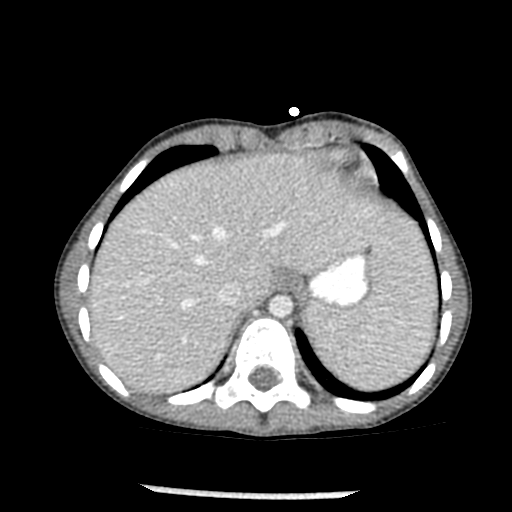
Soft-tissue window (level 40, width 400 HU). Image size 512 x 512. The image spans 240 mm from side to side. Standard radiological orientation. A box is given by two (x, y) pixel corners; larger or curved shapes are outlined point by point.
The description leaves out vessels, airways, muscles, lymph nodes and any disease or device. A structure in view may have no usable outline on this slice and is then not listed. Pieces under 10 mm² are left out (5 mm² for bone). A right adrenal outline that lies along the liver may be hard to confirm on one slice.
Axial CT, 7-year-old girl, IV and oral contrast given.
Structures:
[{"structure": "spinal canal", "location": ["(250, 365)-(277, 392)"]},
{"structure": "right lung", "location": ["outline (175, 146) (211, 146) (216, 150) (216, 152) (202, 159) (180, 165) (166, 172) (132, 196) (116, 211) (116, 207) (123, 195) (145, 168) (159, 154)"], "area": "3.7 cm²"},
{"structure": "left lung", "location": ["outline (298, 330) (303, 333) (313, 353) (320, 363) (337, 380) (351, 389) (357, 395) (356, 396) (345, 397) (337, 395) (328, 390) (318, 381) (304, 361) (298, 347) (296, 339) (296, 332)", "outline (367, 144) (380, 149) (401, 172) (421, 210) (426, 229) (425, 233) (420, 223) (382, 189) (376, 168) (364, 149) (364, 146)", "outline (408, 381) (409, 382) (406, 386) (392, 395) (382, 398) (372, 396) (373, 394) (388, 390)"], "area": "6.5 cm²"},
{"structure": "heart", "location": ["outline (334, 145) (348, 145) (355, 147) (367, 157) (373, 167) (378, 182) (377, 189) (374, 193) (362, 191) (350, 184) (321, 161) (315, 153)"], "area": "4.0 cm²"},
{"structure": "esophagus", "location": ["(273, 270)-(302, 290)"], "area": "1.2 cm²"},
{"structure": "liver", "location": ["outline (272, 152) (301, 154) (369, 200) (410, 218) (423, 236) (435, 283) (422, 261) (386, 243) (342, 252) (309, 272) (288, 266) (278, 267) (266, 291) (238, 320) (223, 355) (203, 379) (165, 392) (148, 393) (133, 388) (103, 357) (94, 342) (90, 325) (90, 279) (109, 226) (134, 198) (173, 172) (209, 160)"], "area": "96.7 cm²"},
{"structure": "spleen", "location": ["outline (382, 248) (406, 254) (425, 271) (435, 297) (434, 328) (425, 356) (408, 376) (386, 387) (360, 389) (339, 378) (322, 359) (304, 325) (304, 301) (344, 310) (358, 306) (371, 288) (369, 256)"], "area": "26.3 cm²"},
{"structure": "stomach", "location": ["outline (353, 252) (365, 254) (369, 275) (368, 290) (357, 304) (351, 307) (339, 307) (316, 301) (304, 295) (306, 282) (312, 274) (329, 263)"], "area": "5.8 cm²"},
{"structure": "bones", "location": ["(77, 264)-(89, 291)", "(78, 307)-(90, 340)", "(88, 223)-(102, 248)", "(99, 364)-(128, 395)", "(120, 160)-(145, 191)", "outline (208, 383) (211, 383) (213, 387) (213, 390) (209, 397) (206, 397) (192, 404) (173, 404) (169, 401) (169, 398) (172, 396) (194, 390)", "outline (264, 318) (275, 320) (287, 333) (294, 354) (295, 382) (308, 395) (309, 402) (301, 408) (292, 401) (279, 400) (269, 409) (262, 411) (249, 400) (241, 399) (222, 408) (216, 402) (216, 390) (223, 386) (235, 371) (236, 351) (246, 328) (255, 320) with a hole (258, 364) (267, 364) (279, 371) (282, 382) (266, 392) (257, 390) (247, 380) (247, 376)", "(335, 398)-(374, 413)", "(391, 151)-(407, 172)", "(409, 364)-(434, 393)", "(428, 219)-(441, 251)", "(440, 311)-(451, 343)", "(441, 271)-(451, 300)"]},
{"structure": "skin surface", "location": ["outline (312, 112) (349, 114) (391, 134) (407, 153) (451, 233) (469, 276) (471, 313) (465, 336) (448, 371) (423, 400) (388, 422) (366, 429) (335, 431) (305, 438) (264, 440) (223, 431) (177, 427) (124, 407) (105, 393) (83, 369) (58, 319) (54, 281) (60, 256) (72, 232) (132, 159) (162, 133) (200, 119) (272, 123)"]}]